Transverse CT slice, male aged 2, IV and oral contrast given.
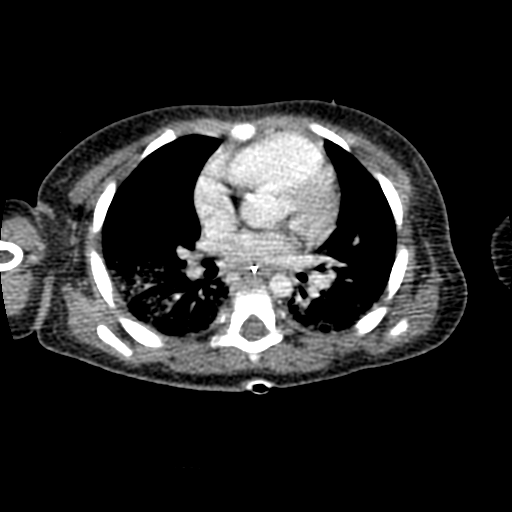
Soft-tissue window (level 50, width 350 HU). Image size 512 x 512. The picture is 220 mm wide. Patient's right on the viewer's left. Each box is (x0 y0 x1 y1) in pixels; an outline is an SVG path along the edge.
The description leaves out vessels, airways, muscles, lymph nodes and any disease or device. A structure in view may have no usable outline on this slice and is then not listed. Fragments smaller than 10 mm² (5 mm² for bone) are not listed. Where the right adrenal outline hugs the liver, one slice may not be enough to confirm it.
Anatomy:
[{"structure": "right lung", "location": ["outline M191 135L218 141L193 185L192 201L199 234L190 246L179 243L175 247V255L184 263L176 270L195 287V298L183 306L182 301L189 289H179L173 281L174 271L153 257L146 264L161 267L163 280L126 302L118 295L112 277L129 270L117 261L109 262L104 255L103 229L108 209L119 188L144 159L166 144Z", "(150 296 173 315)", "(190 300 207 328)", "(217 297 229 311)"]},
{"structure": "heart", "location": ["outline M271 132L296 134L319 148L337 181V222L327 238L311 251L273 258L237 256L213 242L202 229L195 211L194 190L206 162L220 146L228 142L245 143Z"]},
{"structure": "spinal canal", "location": ["(241 316 265 339)"]},
{"structure": "esophagus", "location": ["(243 260 266 278)"]},
{"structure": "left lung", "location": ["outline M328 143L350 154L379 186L391 212L395 246L387 280L378 296L367 307L359 303L353 305L355 315L348 323L339 326L327 321V328L321 330L300 323L290 311V302L306 308L318 299H324L340 270L348 266L345 261L331 255L326 245L338 229L342 206V187L326 150Z"]},
{"structure": "bones", "location": ["(0 241 22 270)", "outline M93 251L100 258L109 278L113 303L112 306L104 299L94 279L91 268L90 255Z", "(93 183 114 231)", "(97 325 131 356)", "outline M121 318H125L143 326L156 335L161 344L157 347H152L140 343L126 330L120 321Z", "outline M167 130H171L174 133L175 137L142 156L150 143Z", "outline M258 290L264 291L269 298L271 309L274 314V327L281 335V339L277 343L257 352L255 354V359L251 358L249 352L236 346L213 345V341L217 342L228 332L231 316L235 310L237 294H255Z with a hole M252 313L262 320L270 333L259 340L249 342L238 332L243 321Z", "(232 124 254 139)", "(279 311 285 317)", "outline M313 124L321 126L339 136L347 144L348 148L346 149L327 137L315 132L311 127Z", "(356 308 385 333)", "(376 174 402 224)", "(389 249 408 297)", "(391 321 407 335)"]},
{"structure": "skin surface", "location": ["outline M294 99L334 102L381 120L406 138L429 167L443 198L453 246L466 285L461 317L440 344L409 359L324 381L221 392L161 385L113 373L54 352L14 329L1 305V211L32 195L56 163L75 145L106 125L155 108Z", "(491 227 510 279)"]}]